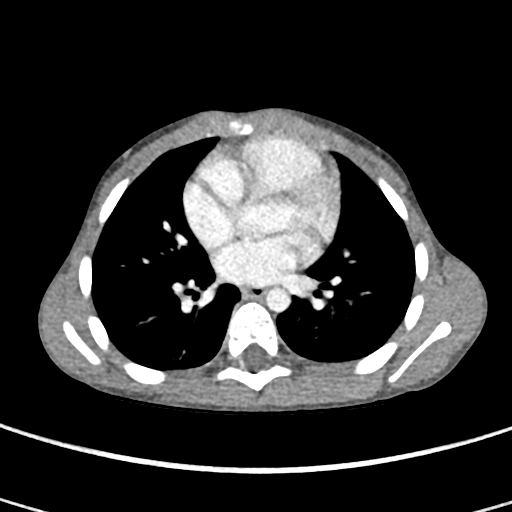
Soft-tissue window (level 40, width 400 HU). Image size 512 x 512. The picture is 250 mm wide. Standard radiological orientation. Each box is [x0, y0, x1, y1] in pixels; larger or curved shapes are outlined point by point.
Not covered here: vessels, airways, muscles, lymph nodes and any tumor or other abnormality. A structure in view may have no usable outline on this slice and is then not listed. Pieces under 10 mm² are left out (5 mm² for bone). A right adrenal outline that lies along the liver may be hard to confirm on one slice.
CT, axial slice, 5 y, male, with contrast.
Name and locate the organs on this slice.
Spinal canal at [242, 344, 269, 369]. Right lung at outline 207,138 213,138 215,142 187,176 181,190 181,208 187,227 207,257 213,278 204,287 198,285 193,277 184,283 175,281 170,287 179,301 180,311 193,314 193,325 200,311 217,298 222,285 234,286 239,298 231,306 221,344 211,358 188,367 150,367 131,359 110,338 94,304 92,260 108,219 135,180 163,154 with a hole 163,219 188,239 186,248 169,250 175,246 175,241 162,229 with a hole 149,315 157,317 147,324 136,325; about 45.4 cm² on this slice. Left lung at outline 338,157 347,159 358,168 401,219 413,250 415,271 403,317 376,349 353,359 320,360 292,349 280,334 276,321 296,301 303,300 317,313 327,306 332,315 335,313 332,299 342,277 334,275 318,279 308,271 326,254 346,226 348,197 with a hole 343,247 350,249 350,258 356,260 354,264 348,264 341,255; about 34.2 cm² on this slice. Heart: outline 255,134 292,136 321,149 337,170 339,201 333,235 311,264 269,281 245,285 227,279 213,268 210,254 188,223 184,188 215,147 233,138; about 44.1 cm² on this slice. Esophagus: [247, 287, 266, 297]. Skeleton at outline 64,322 68,322 71,325 81,340 98,358 98,363 92,363 68,339 63,328; [79, 257, 91, 296]; outline 91,316 96,317 100,321 105,330 108,342 106,349 101,348 91,334 88,324 88,319; outline 126,179 128,182 123,192 108,216 104,221 101,222 99,219 99,214 104,202 111,191 120,182; [124, 363, 164, 384]; outline 275,366 286,368 289,370 289,373 287,375 279,375 271,379 258,390 251,388 243,382 230,377 223,379 218,378 218,374 229,367 246,371 251,374 256,374 260,371 265,371; [228, 302, 277, 356]; [230, 122, 240, 130]; [240, 124, 252, 133]; outline 391,342 396,344 396,348 382,366 369,373 356,372 358,364 364,358; outline 380,179 382,179 398,195 403,202 407,212 406,219 403,218 396,211 383,192 379,184; outline 443,321 449,324 451,328 449,333 429,344 413,359 394,381 390,381 389,378 399,369 403,363 429,337 435,328; [405, 295, 423, 329]; [415, 243, 428, 280]. Outer skin contour at outline 260,108 289,108 336,122 376,144 400,166 434,234 473,271 483,288 487,305 485,318 467,352 444,377 419,391 366,403 282,411 217,410 133,399 101,391 65,373 44,348 38,329 38,314 46,289 70,251 94,191 108,167 145,136 187,116 208,110 252,111.